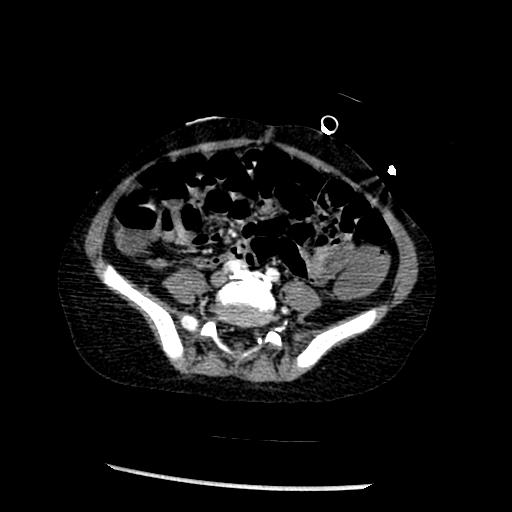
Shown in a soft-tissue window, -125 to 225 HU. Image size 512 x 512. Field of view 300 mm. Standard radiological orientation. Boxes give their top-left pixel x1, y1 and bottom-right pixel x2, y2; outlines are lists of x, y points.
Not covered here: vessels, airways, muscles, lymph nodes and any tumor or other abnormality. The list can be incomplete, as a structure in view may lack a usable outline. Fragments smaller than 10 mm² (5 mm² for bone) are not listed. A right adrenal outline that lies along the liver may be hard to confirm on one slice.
Transverse CT slice, girl aged 6, IV and oral contrast given.
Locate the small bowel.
Outline [263, 146, 285, 150, 322, 173, 352, 184, 381, 214, 393, 234, 392, 242, 383, 246, 359, 241, 344, 266, 322, 286, 292, 274, 275, 256, 254, 268, 236, 259, 209, 268, 199, 267, 197, 259, 221, 251, 238, 237, 239, 232, 228, 219, 214, 216, 209, 223, 221, 230, 223, 238, 219, 243, 194, 246, 178, 239, 177, 216, 191, 197, 190, 181, 204, 171, 215, 151, 238, 152].
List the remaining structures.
- Large bowel: outline [195, 155, 202, 155, 205, 163, 187, 181, 189, 195, 175, 213, 174, 239, 171, 242, 157, 241, 144, 253, 149, 258, 163, 258, 171, 266, 153, 267, 135, 256, 122, 253, 113, 238, 117, 204, 140, 188, 138, 180, 149, 166]; x1=333 y1=245 x2=391 y2=299
- Bone: outline [109, 266, 132, 288, 157, 304, 169, 315, 182, 347, 180, 355, 172, 357, 164, 349, 160, 334, 154, 321, 141, 306, 105, 282, 104, 274]; x1=183 y1=316 x2=196 y2=329; outline [208, 322, 214, 323, 216, 329, 216, 337, 218, 341, 226, 348, 226, 350, 220, 347, 210, 335, 203, 335, 201, 333, 202, 328]; x1=219 y1=281 x2=274 y2=311; x1=265 y1=327 x2=282 y2=345; outline [372, 310, 375, 312, 375, 316, 373, 321, 365, 329, 336, 341, 326, 349, 313, 363, 304, 367, 298, 365, 298, 357, 317, 336]
- Body surface (skin): outline [208, 116, 243, 118, 265, 124, 316, 126, 328, 136, 341, 139, 377, 174, 395, 201, 427, 237, 435, 262, 433, 305, 419, 340, 403, 366, 388, 381, 357, 395, 316, 403, 222, 401, 117, 383, 97, 373, 80, 356, 58, 294, 60, 259, 76, 221, 92, 197, 135, 154, 161, 136]